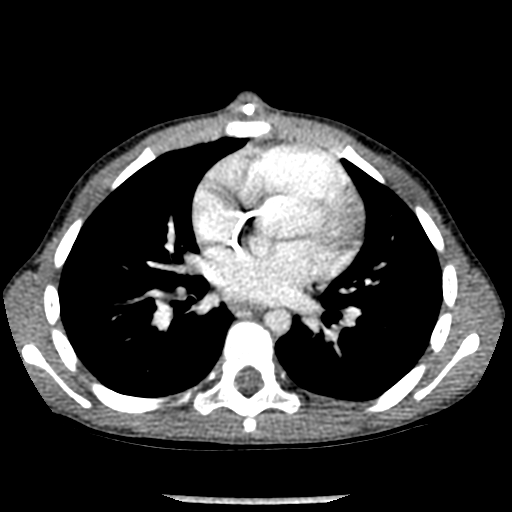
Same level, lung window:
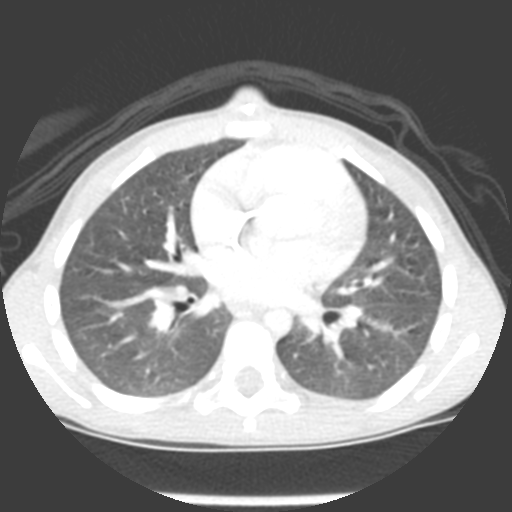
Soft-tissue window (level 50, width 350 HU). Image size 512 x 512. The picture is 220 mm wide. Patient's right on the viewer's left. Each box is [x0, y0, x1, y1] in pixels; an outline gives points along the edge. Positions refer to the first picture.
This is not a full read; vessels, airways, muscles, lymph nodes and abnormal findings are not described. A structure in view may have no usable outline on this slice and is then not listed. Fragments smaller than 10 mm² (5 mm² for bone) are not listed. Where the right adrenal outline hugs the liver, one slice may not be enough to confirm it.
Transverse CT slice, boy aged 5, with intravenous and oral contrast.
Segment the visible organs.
[{"structure": "vertebral canal", "location": ["outline 243,368 251,368 259,371 262,378 262,383 258,389 252,391 243,391 235,386 235,375 239,370"]},
{"structure": "right lung", "location": ["outline 222,138 243,140 244,143 212,164 193,191 190,220 197,249 186,250 179,262 171,258 166,262 153,259 145,262 156,270 200,276 207,283 206,291 198,297 183,285 152,287 123,302 130,305 150,298 155,308 149,325 164,333 168,332 174,318 172,304 175,301 193,298 186,312 196,316 204,316 224,306 232,319 221,351 200,380 180,391 158,396 116,391 105,385 84,364 68,337 60,312 59,294 64,264 88,218 132,175 167,152 with a hole 170,215 174,218 178,238 171,257 163,247"]},
{"structure": "left lung", "location": ["outline 345,161 385,186 412,212 435,251 441,274 441,303 423,352 406,373 382,393 369,399 346,399 306,389 290,377 276,354 277,341 297,321 312,337 321,334 340,357 342,350 338,340 341,332 354,327 363,313 360,307 350,304 339,310 336,321 327,325 322,320 326,310 320,300 322,294 352,264 366,239 366,205 344,166 with a hole 367,276 378,278 380,283 366,287 363,279 with a hole 352,284 357,289 351,294 343,295 337,291"]},
{"structure": "heart", "location": ["outline 267,142 297,142 328,152 348,175 363,206 364,232 357,252 305,306 269,306 230,297 216,289 197,264 200,249 192,212 201,180 223,158 245,146"]},
{"structure": "esophagus", "location": ["[232, 302, 263, 318]"]},
{"structure": "bone", "location": ["outline 26,344 34,345 54,373 74,393 88,401 90,405 88,407 84,407 72,397 45,369 35,364 27,362 22,353 22,349", "[44, 286, 59, 323]", "[52, 331, 75, 370]", "[54, 221, 80, 265]", "outline 96,385 102,386 125,396 146,398 154,401 150,409 140,413 119,411 106,405 97,396 94,390 94,386", "outline 146,148 150,149 154,157 115,187 113,183 116,178 131,163 136,160", "outline 240,322 252,322 268,332 272,343 271,361 275,381 283,392 296,396 299,405 295,411 289,413 277,407 267,407 252,416 241,415 224,405 206,414 195,407 197,395 212,389 221,380 224,372 222,366 226,361 226,340 232,327 with a hole 248,364 260,371 264,386 250,398 245,398 235,389 233,380 237,371", "outline 234,121 262,121 267,123 270,128 265,133 262,133 257,136 237,136 233,134 231,135 227,133 226,128 230,122", "[243, 418, 255, 431]", "outline 347,146 349,146 362,159 374,168 380,174 382,181 379,181 347,158 343,156 339,157 338,153 341,153", "outline 421,366 423,367 423,371 420,378 416,384 397,403 382,411 374,411 371,409 380,402 383,395 389,389 412,370", "outline 472,333 475,333 479,339 477,348 472,353 460,358 427,394 420,399 417,399 414,395 420,390 427,387 439,375 451,361 459,349 461,343", "[416, 208, 443, 249]", "[431, 314, 451, 351]", "[443, 266, 457, 305]"]},
{"structure": "body surface (skin)", "location": ["outline 246,93 281,108 322,116 355,128 402,156 434,187 489,275 502,307 501,324 490,357 475,385 460,400 413,423 362,437 299,445 221,445 139,439 101,432 63,416 43,397 24,364 2,305 2,292 9,280 36,248 71,188 102,155 146,128 213,110"]}]